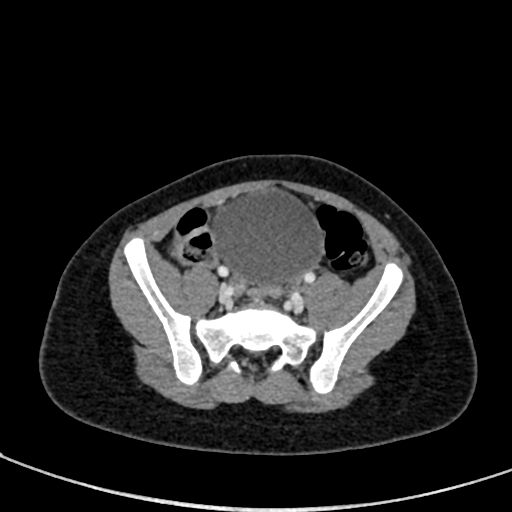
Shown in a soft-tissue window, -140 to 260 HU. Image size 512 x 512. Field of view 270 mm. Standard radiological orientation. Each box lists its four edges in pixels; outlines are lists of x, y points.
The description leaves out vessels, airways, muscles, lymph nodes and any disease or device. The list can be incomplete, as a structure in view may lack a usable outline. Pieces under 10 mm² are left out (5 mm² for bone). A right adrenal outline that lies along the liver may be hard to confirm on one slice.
Axial CT, girl aged 4, with contrast.
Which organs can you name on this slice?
Small intestine, large intestine and urinary bladder.
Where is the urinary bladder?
Outline (265, 188) (280, 190) (301, 202) (315, 219) (322, 237) (316, 264) (281, 283) (261, 283) (241, 275) (223, 261) (216, 244) (216, 213) (234, 200).
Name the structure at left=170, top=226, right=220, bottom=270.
Small intestine.
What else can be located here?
Large intestine: left=175, top=207, right=207, bottom=236; left=247, top=283, right=282, bottom=299; outline (323, 204) (330, 204) (347, 210) (361, 223) (367, 243) (367, 254) (364, 262) (358, 268) (351, 271) (339, 271) (328, 263) (324, 255) (324, 235) (316, 211)
Bones: outline (134, 238) (143, 241) (149, 269) (165, 300) (175, 312) (190, 318) (189, 340) (197, 352) (201, 364) (201, 371) (192, 384) (184, 383) (177, 376) (172, 350) (163, 324) (134, 277) (124, 253) (124, 248); outline (246, 309) (272, 310) (287, 316) (299, 326) (312, 329) (315, 339) (307, 347) (305, 356) (298, 363) (285, 362) (279, 369) (273, 370) (273, 365) (283, 353) (279, 345) (252, 350) (240, 343) (234, 343) (219, 361) (213, 361) (197, 334) (197, 323) (200, 320) (215, 320) (228, 313); left=230, top=362, right=239, bottom=371; outline (389, 263) (395, 264) (402, 273) (397, 289) (382, 310) (350, 344) (343, 356) (332, 388) (325, 393) (316, 391) (310, 378) (310, 372) (312, 366) (322, 354) (325, 333) (344, 326) (363, 309) (373, 295) (385, 267)
Skin surface: outline (252, 154) (303, 154) (340, 164) (388, 195) (433, 243) (459, 293) (477, 358) (473, 395) (463, 412) (444, 429) (388, 447) (324, 457) (279, 459) (199, 453) (152, 447) (95, 431) (71, 418) (48, 396) (38, 368) (40, 342) (59, 280) (81, 244) (108, 217) (138, 198) (209, 164)